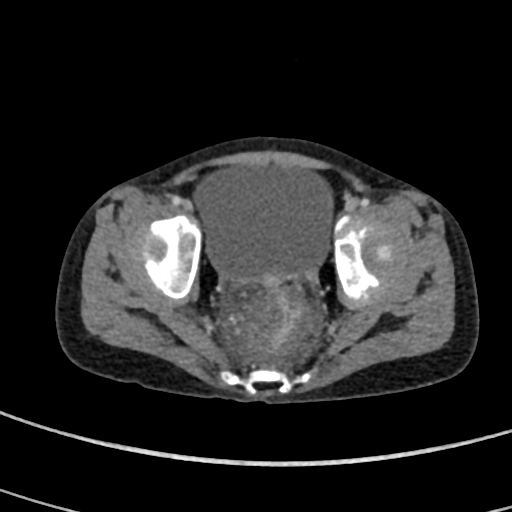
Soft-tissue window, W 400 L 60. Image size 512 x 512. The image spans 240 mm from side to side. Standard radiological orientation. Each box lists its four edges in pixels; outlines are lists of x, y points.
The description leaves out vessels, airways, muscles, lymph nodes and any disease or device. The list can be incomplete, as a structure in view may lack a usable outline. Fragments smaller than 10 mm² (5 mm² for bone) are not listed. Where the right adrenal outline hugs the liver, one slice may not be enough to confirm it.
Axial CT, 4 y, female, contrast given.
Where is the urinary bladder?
Outline (233, 164) (301, 166) (324, 178) (333, 192) (333, 209) (329, 244) (319, 265) (244, 278) (231, 278) (217, 270) (207, 250) (193, 191) (203, 177).
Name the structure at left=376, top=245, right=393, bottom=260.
Left femoral head.
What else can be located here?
- Rectum: outline (284, 285) (296, 286) (307, 295) (311, 308) (312, 328) (306, 339) (290, 353) (281, 356) (263, 355) (253, 351) (246, 344) (243, 332) (244, 310) (255, 294)
- Uterus and cervix: outline (292, 273) (296, 273) (297, 276) (281, 282) (276, 287) (271, 288) (265, 288) (260, 283) (255, 281) (249, 281) (244, 284) (241, 284) (239, 281) (269, 274)
- Other bones: outline (177, 216) (184, 216) (193, 224) (199, 231) (200, 237) (197, 267) (189, 290) (184, 296) (174, 298) (165, 294) (154, 283) (145, 265) (148, 259) (160, 262) (166, 256) (168, 248) (165, 241) (152, 232) (151, 225) (155, 221); left=222, top=372, right=240, bottom=384; left=246, top=370, right=290, bottom=393; outline (364, 228) (363, 236) (357, 239) (359, 242) (359, 256) (366, 271) (377, 280) (378, 284) (375, 286) (370, 285) (368, 287) (368, 294) (366, 297) (360, 296) (355, 298) (349, 296) (344, 291) (340, 280) (336, 265) (335, 242) (336, 240) (345, 237) (350, 231) (353, 231) (357, 235)
- Skin surface: outline (251, 136) (298, 138) (335, 148) (422, 190) (449, 211) (469, 249) (479, 309) (475, 349) (457, 374) (433, 385) (400, 393) (343, 402) (275, 407) (155, 391) (95, 375) (67, 356) (55, 323) (56, 288) (68, 242) (89, 207) (114, 186) (184, 154) (211, 144)